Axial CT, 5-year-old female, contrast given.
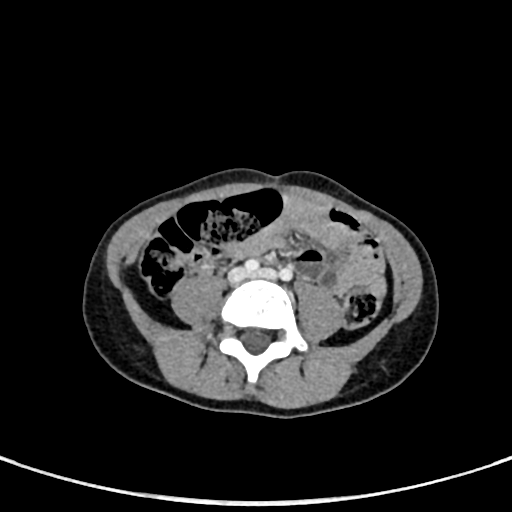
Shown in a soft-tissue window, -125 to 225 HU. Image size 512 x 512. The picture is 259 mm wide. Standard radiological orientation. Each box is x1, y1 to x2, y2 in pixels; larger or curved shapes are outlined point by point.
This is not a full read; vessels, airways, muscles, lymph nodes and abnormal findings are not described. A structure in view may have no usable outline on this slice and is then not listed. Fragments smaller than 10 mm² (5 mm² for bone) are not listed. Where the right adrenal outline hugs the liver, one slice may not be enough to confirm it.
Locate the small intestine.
Outline [287, 194, 345, 210, 371, 231, 379, 241, 385, 259, 386, 294, 383, 298, 366, 285, 353, 285, 336, 297, 307, 280, 296, 279, 295, 268, 288, 258, 316, 242, 293, 230, 287, 236, 285, 248, 271, 249, 244, 259, 229, 259, 210, 274, 187, 270, 190, 256, 197, 253, 209, 256, 228, 254, 267, 230, 284, 214].
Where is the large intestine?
Outline [262, 187, 274, 187, 283, 197, 283, 211, 274, 222, 231, 251, 222, 254, 192, 253, 185, 261, 185, 273, 174, 292, 166, 299, 152, 295, 138, 272, 138, 256, 153, 228, 166, 214, 189, 201]; x1=340 y1=287 x2=380 y2=330.
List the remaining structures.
Bones: outline [248, 282, 270, 282, 286, 293, 297, 331, 305, 343, 303, 349, 293, 347, 285, 356, 269, 361, 253, 381, 248, 378, 245, 366, 235, 356, 221, 350, 221, 342, 228, 338, 237, 340, 248, 353, 255, 356, 263, 353, 271, 344, 283, 341, 286, 332, 280, 327, 236, 325, 223, 317, 222, 310, 229, 297, 237, 288]
Skin surface: outline [233, 168, 270, 174, 310, 171, 324, 175, 385, 210, 416, 235, 435, 274, 437, 327, 425, 357, 399, 385, 351, 407, 303, 417, 274, 418, 212, 411, 184, 403, 126, 379, 100, 356, 86, 329, 82, 296, 90, 261, 106, 230, 122, 214, 144, 200, 203, 176]